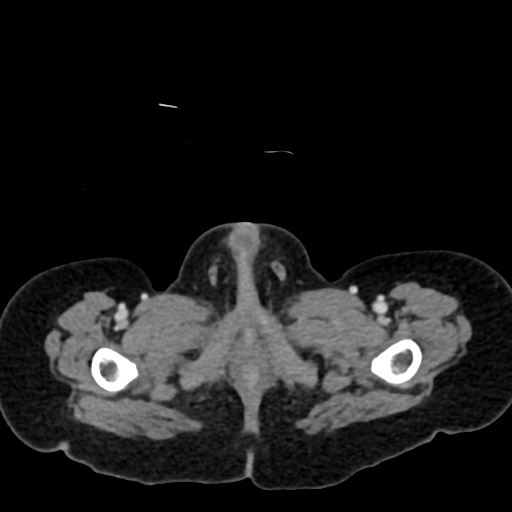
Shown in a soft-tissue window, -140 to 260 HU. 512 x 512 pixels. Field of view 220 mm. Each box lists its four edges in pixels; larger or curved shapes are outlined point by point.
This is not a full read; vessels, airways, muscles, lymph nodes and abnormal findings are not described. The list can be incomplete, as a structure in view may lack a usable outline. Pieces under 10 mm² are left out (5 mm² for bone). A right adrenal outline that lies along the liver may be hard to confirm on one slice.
Axial CT, male, 3 years old, contrast given.
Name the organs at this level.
Right proximal femur and left proximal femur.
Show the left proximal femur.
Outline (405, 339) (410, 339) (415, 342) (421, 352) (421, 360) (414, 374) (401, 383) (390, 383) (380, 375) (373, 373) (371, 370) (372, 361) (391, 346).
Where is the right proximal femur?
Outline (103, 347) (108, 348) (120, 354) (129, 361) (135, 363) (137, 368) (137, 376) (126, 386) (117, 391) (111, 391) (103, 388) (96, 382) (92, 375) (92, 363) (94, 355).
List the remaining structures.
- Skin surface: outline (233, 222) (265, 223) (286, 230) (300, 242) (315, 265) (328, 274) (342, 272) (383, 254) (434, 249) (468, 254) (493, 267) (509, 278) (511, 285) (510, 411) (484, 427) (435, 438) (335, 485) (300, 491) (271, 491) (238, 482) (149, 485) (117, 479) (61, 455) (36, 450) (1, 423) (1, 304) (24, 283) (49, 268) (100, 257) (127, 260) (154, 280) (164, 281) (175, 273) (196, 239) (216, 226)